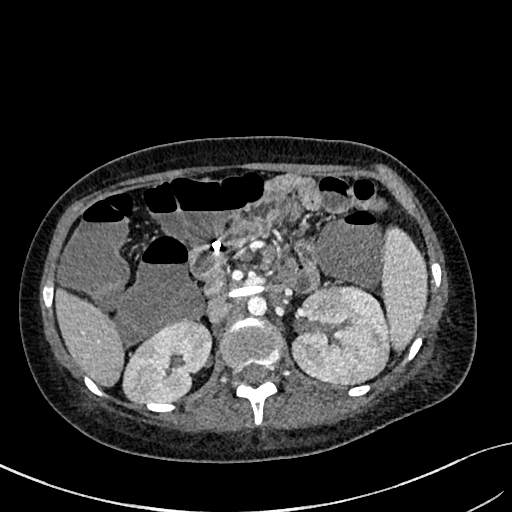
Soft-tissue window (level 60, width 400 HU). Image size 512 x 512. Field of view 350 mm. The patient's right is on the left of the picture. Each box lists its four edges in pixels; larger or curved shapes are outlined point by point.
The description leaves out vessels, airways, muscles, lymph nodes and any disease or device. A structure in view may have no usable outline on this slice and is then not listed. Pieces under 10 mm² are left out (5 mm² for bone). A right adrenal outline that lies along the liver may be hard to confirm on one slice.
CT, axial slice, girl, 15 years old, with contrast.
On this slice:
- Spinal canal: left=240, top=363, right=269, bottom=384
- Liver: outline (59, 288) (97, 308) (115, 326) (122, 345) (123, 364) (113, 384) (103, 385) (95, 381) (70, 353) (56, 314) (55, 293)
- Spleen: outline (393, 225) (400, 228) (417, 247) (424, 260) (427, 274) (427, 295) (421, 319) (414, 335) (399, 352) (393, 348) (390, 340) (388, 313) (382, 291) (385, 233)
- Duodenum: outline (272, 283) (284, 283) (285, 287) (282, 291) (277, 293) (254, 295) (242, 303) (227, 300) (222, 296) (222, 292) (233, 285) (247, 287) (255, 285) (266, 285)
- Small intestine: outline (289, 172) (315, 179) (331, 175) (349, 182) (368, 178) (375, 183) (391, 210) (386, 214) (375, 214) (364, 208) (336, 213) (305, 210) (293, 221) (281, 217) (226, 259) (227, 286) (219, 294) (207, 297) (202, 290) (204, 284) (190, 271) (191, 252) (219, 234) (235, 216) (253, 206) (263, 195) (267, 179); left=276, top=238, right=320, bottom=294
- Large intestine: outline (245, 171) (262, 177) (264, 187) (261, 196) (232, 216) (220, 232) (202, 245) (193, 247) (189, 253) (189, 277) (206, 302) (207, 312) (199, 320) (174, 321) (125, 349) (111, 312) (106, 313) (87, 296) (70, 292) (56, 283) (58, 262) (79, 224) (80, 214) (96, 200) (174, 177) (214, 179); outline (354, 210) (364, 210) (372, 214) (383, 231) (382, 272) (377, 283) (370, 289) (330, 276) (321, 271) (317, 263) (316, 241) (322, 226)
- Right kidney: outline (182, 321) (202, 324) (211, 337) (211, 346) (204, 364) (189, 373) (189, 389) (180, 398) (169, 402) (141, 403) (129, 399) (124, 394) (122, 379) (135, 351) (159, 330)
- Left kidney: outline (341, 286) (358, 288) (374, 298) (388, 333) (388, 355) (383, 369) (359, 383) (334, 383) (314, 377) (299, 366) (292, 354) (293, 340) (304, 332) (322, 333) (333, 344) (340, 343) (342, 334) (352, 323) (348, 319) (335, 322) (309, 319) (303, 304) (318, 290)
- Bones: left=44, top=288, right=53, bottom=305; left=85, top=378, right=100, bottom=394; left=148, top=403, right=172, bottom=411; left=233, top=318, right=261, bottom=329; outline (266, 382) (272, 383) (275, 387) (275, 391) (264, 400) (261, 421) (257, 423) (254, 419) (254, 411) (250, 401) (245, 397) (239, 396) (236, 393) (236, 391) (238, 387) (241, 385) (249, 386) (255, 389); left=260, top=351, right=277, bottom=365; left=349, top=386, right=368, bottom=395; left=409, top=339, right=421, bottom=358; left=432, top=264, right=441, bottom=284
- Skin surface: outline (232, 136) (297, 136) (366, 144) (399, 160) (433, 193) (449, 216) (465, 252) (477, 315) (471, 364) (460, 385) (449, 396) (335, 449) (248, 463) (169, 461) (118, 451) (78, 430) (48, 402) (28, 365) (18, 317) (24, 262) (47, 212) (75, 182) (116, 158) (171, 142)